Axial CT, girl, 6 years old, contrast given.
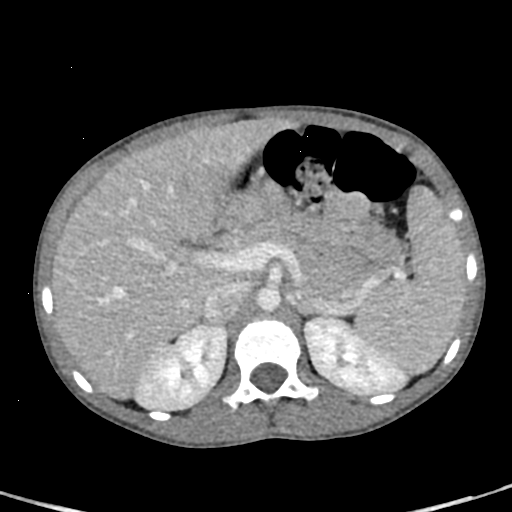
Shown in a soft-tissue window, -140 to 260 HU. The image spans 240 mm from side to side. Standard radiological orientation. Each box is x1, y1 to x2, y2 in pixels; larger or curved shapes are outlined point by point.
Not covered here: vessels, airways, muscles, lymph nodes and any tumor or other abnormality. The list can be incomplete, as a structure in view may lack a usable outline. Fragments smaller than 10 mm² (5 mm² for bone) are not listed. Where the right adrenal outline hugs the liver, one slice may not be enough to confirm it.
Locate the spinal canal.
Outline [263, 362, 274, 362, 281, 366, 284, 371, 283, 381, 275, 389, 259, 389, 252, 381, 253, 369, 255, 366].
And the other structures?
- Liver: outline [261, 118, 287, 119, 295, 124, 269, 133, 253, 147, 231, 182, 225, 215, 207, 233, 189, 244, 183, 253, 185, 261, 196, 268, 232, 274, 236, 278, 211, 287, 203, 299, 200, 320, 160, 343, 147, 355, 133, 380, 128, 399, 108, 396, 77, 365, 56, 328, 52, 266, 56, 246, 70, 216, 104, 172, 129, 154, 184, 132]
- Spleen: outline [418, 185, 435, 194, 457, 231, 465, 264, 465, 293, 459, 320, 443, 353, 429, 369, 414, 374, 362, 333, 355, 324, 355, 317, 374, 290, 412, 281, 416, 275, 408, 214, 410, 194]
- Stomach: outline [268, 182, 279, 186, 294, 211, 304, 216, 329, 222, 376, 220, 389, 225, 402, 243, 400, 259, 378, 269, 376, 263, 362, 253, 343, 246, 307, 241, 278, 222, 260, 220, 243, 227, 235, 218, 228, 217, 235, 199, 252, 195]
- Pancreas: outline [262, 222, 279, 226, 304, 243, 342, 248, 358, 254, 372, 262, 371, 271, 353, 297, 340, 301, 322, 299, 308, 285, 296, 254, 285, 243, 275, 239, 263, 239, 249, 245, 244, 244, 243, 235, 246, 229]
- Duodenum: outline [226, 218, 233, 219, 241, 225, 242, 234, 239, 247, 234, 249, 216, 249, 210, 247, 206, 243, 207, 237]
- Large intestine: outline [303, 124, 373, 133, 404, 153, 419, 174, 404, 194, 369, 215, 335, 220, 301, 211, 277, 181, 269, 177, 250, 181, 247, 175, 254, 153, 266, 137]
- Right kidney: outline [200, 324, 222, 326, 226, 332, 225, 362, 215, 384, 199, 401, 184, 409, 156, 410, 139, 405, 132, 392, 149, 355, 158, 346, 174, 343, 182, 333]
- Left kidney: outline [319, 317, 335, 318, 351, 326, 408, 372, 406, 384, 387, 393, 360, 395, 345, 391, 326, 379, 314, 367, 304, 336, 305, 323]
- Skeleton: x1=42 y1=287 x2=52 y2=313; x1=73 y1=371 x2=91 y2=391; x1=150 y1=411 x2=169 y2=420; outline [263, 320, 281, 322, 291, 330, 299, 346, 296, 360, 297, 378, 306, 387, 316, 388, 317, 394, 311, 399, 288, 395, 270, 397, 266, 400, 257, 397, 247, 403, 237, 401, 234, 408, 224, 399, 236, 391, 241, 380, 240, 367, 235, 357, 236, 342, 248, 324] with a hole [265, 361, 278, 363, 288, 372, 285, 381, 272, 395, 260, 391, 249, 381, 252, 369]; x1=370 y1=394 x2=393 y2=404; x1=444 y1=339 x2=459 y2=363; x1=450 y1=209 x2=461 y2=220; x1=466 y1=255 x2=476 y2=279
- Outer skin contour: outline [270, 105, 324, 106, 366, 114, 409, 131, 440, 158, 467, 201, 483, 254, 485, 295, 471, 348, 458, 371, 433, 396, 401, 417, 358, 435, 324, 440, 267, 439, 226, 447, 190, 448, 157, 441, 121, 427, 89, 409, 72, 394, 53, 368, 42, 344, 34, 312, 32, 283, 36, 247, 48, 210, 62, 187, 81, 166, 136, 130, 190, 112]